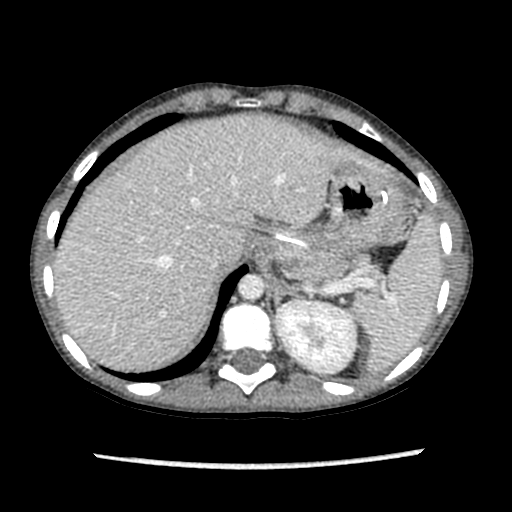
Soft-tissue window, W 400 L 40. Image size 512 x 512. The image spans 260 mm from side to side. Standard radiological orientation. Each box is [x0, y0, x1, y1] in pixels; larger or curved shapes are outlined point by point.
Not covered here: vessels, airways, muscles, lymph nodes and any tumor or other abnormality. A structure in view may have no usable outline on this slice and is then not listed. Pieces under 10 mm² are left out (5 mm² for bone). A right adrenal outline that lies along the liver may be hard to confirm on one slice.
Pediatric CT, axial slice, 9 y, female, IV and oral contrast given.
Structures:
- Vertebral canal: outline 241,348 252,348 257,350 259,353 261,357 261,364 256,371 252,373 244,373 236,370 233,367 231,362 232,354 236,350
- Right lung: outline 168,114 177,115 178,118 169,125 127,147 84,186 80,196 65,219 65,222 60,230 59,225 61,218 72,195 80,181 97,159 111,145 129,133 159,116; outline 242,266 246,267 246,271 237,281 219,318 217,333 211,349 195,368 176,377 156,381 136,381 123,376 127,374 142,374 161,370 175,364 187,356 200,343 208,330 216,309 222,283 230,274
- Left lung: outline 336,122 345,124 361,134 379,142 402,162 410,172 411,176 408,176 391,164 342,138 334,129 334,124
- Liver: outline 242,114 261,114 281,120 320,144 355,152 388,169 389,173 360,161 345,161 331,172 325,199 309,220 289,223 256,213 240,256 223,273 211,296 201,329 181,352 167,361 136,371 112,369 96,362 69,332 57,306 54,260 68,225 92,190 158,135 184,124
- Spleen: outline 425,208 433,215 439,238 438,290 415,344 400,358 370,375 366,366 366,349 372,337 355,317 352,303 362,293 379,298 386,295 394,263
- Stomach: outline 351,164 380,172 407,189 412,199 407,231 393,243 363,250 341,276 317,280 287,276 256,243 261,223 326,226 332,215 332,180 340,169
- Pancreas: [351, 253, 369, 269]
- Left adrenal: outline 274,277 285,289 301,294 305,297 299,298 286,293 280,298 278,305 275,307 272,290 269,285 269,280
- Left kidney: outline 300,301 337,306 353,317 356,344 351,359 340,370 324,374 304,367 289,354 279,338 275,328 278,310 285,303
- Bone: [43, 266, 53, 295]; [47, 211, 59, 238]; [63, 334, 89, 367]; [74, 152, 96, 180]; [127, 383, 159, 395]; outline 267,363 271,364 275,371 271,376 259,382 249,393 246,393 235,382 226,379 219,374 219,371 225,365 229,365 241,374 250,375 257,372 261,367; outline 244,304 258,307 267,316 269,321 269,336 267,338 270,343 269,349 256,349 245,345 236,349 227,349 225,347 226,340 223,330 225,314 231,308; [234, 96, 260, 107]; [323, 382, 353, 395]; [360, 123, 381, 141]; outline 418,347 422,350 419,357 407,369 390,379 386,379 386,377 391,373 396,366; [418, 173, 436, 202]; [437, 280, 449, 312]; [439, 223, 451, 254]
- Body surface (skin): outline 201,82 245,86 294,84 338,94 385,123 414,148 446,183 469,231 473,255 471,281 463,305 444,339 424,366 406,382 371,399 321,411 191,413 151,407 118,397 81,378 60,356 40,317 30,281 32,239 44,205 76,160 110,125 154,96